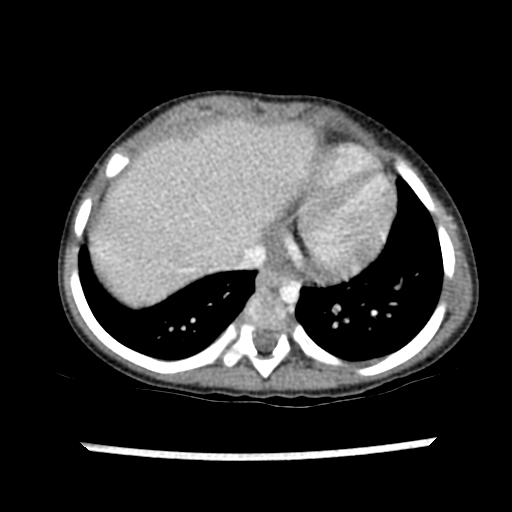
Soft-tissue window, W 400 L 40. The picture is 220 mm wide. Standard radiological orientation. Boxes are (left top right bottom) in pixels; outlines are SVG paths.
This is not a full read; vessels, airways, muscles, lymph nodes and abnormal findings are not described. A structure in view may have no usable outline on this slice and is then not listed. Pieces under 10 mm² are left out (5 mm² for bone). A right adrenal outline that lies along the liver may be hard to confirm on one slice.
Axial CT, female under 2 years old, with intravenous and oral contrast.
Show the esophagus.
At (256 270 281 287).
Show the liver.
Outline M221 122L305 126L314 139V154L306 180L281 216L237 262L207 273L144 305L122 302L104 284L91 253V233L100 207L140 153L158 144L194 138Z.
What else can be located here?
- Spinal canal: (254 329 277 352)
- Right lung: outline M83 247L87 250L97 281L112 298L131 310L154 306L190 284L221 272L253 271V292L232 321L203 349L178 359L154 357L120 342L97 320L80 280L78 256Z
- Left lung: outline M398 180H402L424 206L437 234L442 268L439 295L422 327L399 348L366 359H346L319 345L297 319L300 291L348 283L379 257L398 214Z with a hole M335 302L342 306L337 316L330 312Z with a hole M344 316H348L350 322L332 329L331 323Z
- Heart: outline M341 144L357 145L370 153L393 184L396 213L389 234L374 257L350 279L330 282L319 275L312 263L300 238L296 214L318 160L329 149Z
- Bones: outline M74 274L77 275L85 301L98 324L117 342L146 357L162 362H178L201 354L221 338L231 325L234 328L235 336L210 363L172 373H161L148 369L116 353L90 329L82 317L72 293L70 283Z; (75 200 91 234); (106 154 128 176); outline M245 325L251 327L252 342L256 350L254 357L259 360H269L273 358V351L278 344L279 340L283 336L287 341L289 349L266 376H264L257 369L250 356L246 353H243L231 365H227L224 361V357L234 349V346L240 339L241 329Z; outline M297 326H300L305 334L318 347L332 356L335 359V363L322 361L307 354L294 338V332Z; outline M440 307L443 309V312L439 325L429 341L418 352L405 361L379 373H375L372 375H364L360 372L365 368H369L382 362L406 346L424 328L436 310Z; outline M401 164H403L409 169L422 183L431 199L434 207L433 209L426 206L403 177L398 169V166Z; (439 227 454 275)
- Skin surface: outline M206 90L309 94L343 102L384 124L429 165L463 221L473 250L479 284L473 318L447 353L416 373L349 399L192 397L162 391L125 375L101 359L78 336L62 303L58 264L66 217L82 181L108 146L143 114L173 98Z